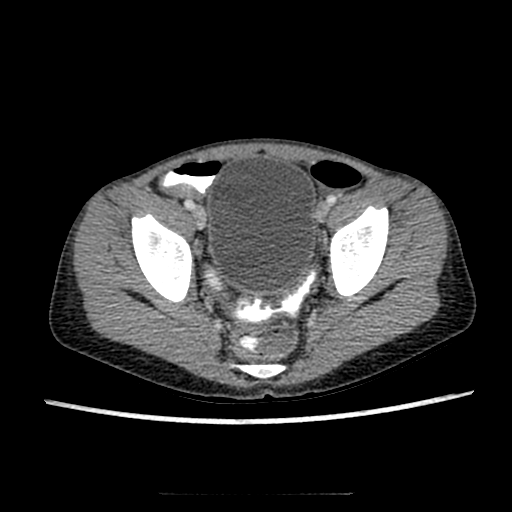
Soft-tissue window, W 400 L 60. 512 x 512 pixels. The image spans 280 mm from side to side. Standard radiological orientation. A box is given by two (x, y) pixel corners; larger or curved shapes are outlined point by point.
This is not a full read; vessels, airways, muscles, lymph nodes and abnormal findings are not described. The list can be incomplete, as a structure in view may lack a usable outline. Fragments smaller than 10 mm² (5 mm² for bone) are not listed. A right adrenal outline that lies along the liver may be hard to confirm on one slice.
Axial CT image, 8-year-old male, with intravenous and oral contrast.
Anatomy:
| Label | Position |
|---|---|
| Large bowel | (156, 161)-(221, 199); outline (313, 265) (320, 274) (319, 285) (305, 308) (296, 316) (286, 320) (232, 321) (223, 313) (211, 289) (211, 279) (213, 276) (217, 276) (228, 289) (242, 295) (273, 296) (282, 294) (291, 289); (311, 160)-(361, 189) |
| Bladder | outline (252, 155) (275, 158) (295, 166) (309, 179) (314, 192) (315, 237) (311, 255) (298, 278) (277, 291) (250, 292) (234, 287) (218, 268) (209, 246) (208, 212) (212, 183) (230, 161) |
| Rectum | (230, 323)-(296, 360) |
| Bone | outline (147, 214) (183, 238) (189, 246) (190, 280) (185, 296) (179, 301) (169, 300) (159, 293) (146, 279) (139, 266) (132, 240) (132, 218) (140, 218); (239, 364)-(284, 377); outline (369, 206) (377, 210) (381, 208) (387, 210) (388, 232) (384, 252) (373, 277) (352, 296) (345, 296) (337, 290) (333, 279) (330, 260) (332, 238) (339, 229) (359, 217) |
| Body surface (skin) | outline (238, 138) (304, 141) (408, 174) (426, 184) (446, 206) (460, 239) (475, 294) (475, 311) (467, 328) (447, 341) (357, 383) (300, 398) (255, 401) (202, 397) (168, 389) (81, 355) (60, 343) (50, 326) (50, 299) (66, 236) (85, 202) (109, 182) (150, 164) (206, 144) |